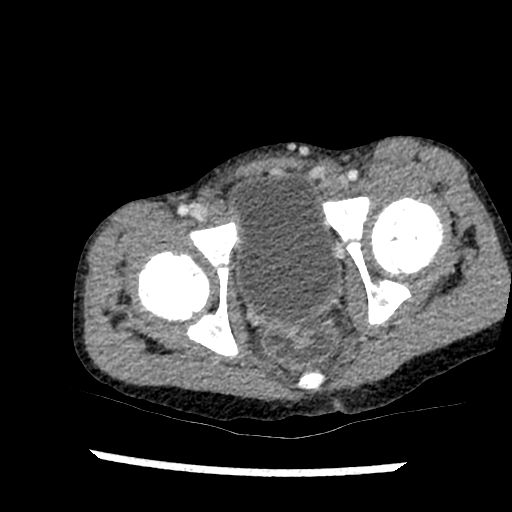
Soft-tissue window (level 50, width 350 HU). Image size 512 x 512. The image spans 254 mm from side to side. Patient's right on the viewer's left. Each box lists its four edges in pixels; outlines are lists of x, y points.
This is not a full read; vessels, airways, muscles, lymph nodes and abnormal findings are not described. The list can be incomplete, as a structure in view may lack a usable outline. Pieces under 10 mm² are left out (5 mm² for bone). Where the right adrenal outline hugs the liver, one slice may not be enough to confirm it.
Axial CT, 9 y, male, with intravenous contrast.
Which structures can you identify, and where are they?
Urinary bladder: outline (290, 173) (308, 175) (317, 188) (339, 260) (341, 283) (337, 301) (326, 311) (302, 321) (278, 322) (251, 308) (240, 293) (235, 261) (238, 229) (228, 206) (227, 192) (242, 180); about 33.1 cm² on this slice. Rectum: outline (319, 317) (331, 320) (339, 335) (337, 347) (326, 361) (316, 367) (296, 371) (284, 369) (271, 362) (264, 355) (261, 339) (269, 327) (275, 324) (298, 324); about 8.0 cm² on this slice. Right femoral head: outline (160, 252) (189, 256) (207, 277) (209, 283) (207, 299) (199, 310) (186, 319) (173, 320) (156, 315) (150, 312) (140, 300) (138, 284) (141, 270) (152, 257); about 9.5 cm² on this slice. Left femoral head: outline (403, 198) (426, 203) (435, 211) (443, 226) (443, 241) (435, 255) (421, 269) (398, 274) (387, 270) (376, 260) (371, 235) (373, 226) (383, 210); about 10.6 cm² on this slice. Other bones at outline (219, 267) (226, 267) (228, 269) (226, 311) (229, 328) (237, 348) (237, 352) (231, 356) (218, 353) (199, 342) (190, 339) (187, 334) (190, 326) (197, 323) (205, 315) (213, 315) (219, 307) (220, 282) (217, 272); left=190, top=222, right=237, bottom=266; left=299, top=373, right=322, bottom=388; left=323, top=197, right=369, bottom=241; outline (351, 242) (358, 242) (360, 244) (359, 248) (362, 253) (369, 280) (372, 284) (378, 287) (380, 282) (388, 280) (405, 286) (410, 293) (410, 296) (405, 299) (388, 318) (379, 324) (371, 324) (368, 321) (368, 298) (366, 287) (358, 267) (346, 248). Outer skin contour: outline (391, 136) (427, 138) (459, 153) (480, 178) (510, 230) (510, 302) (497, 336) (485, 352) (372, 411) (273, 421) (221, 421) (189, 415) (118, 393) (85, 368) (76, 352) (72, 330) (76, 271) (89, 237) (111, 213) (129, 202) (187, 186) (224, 161) (253, 148) (284, 142) (349, 148).